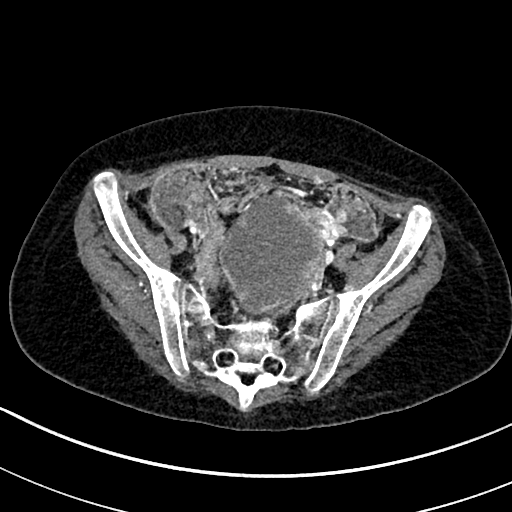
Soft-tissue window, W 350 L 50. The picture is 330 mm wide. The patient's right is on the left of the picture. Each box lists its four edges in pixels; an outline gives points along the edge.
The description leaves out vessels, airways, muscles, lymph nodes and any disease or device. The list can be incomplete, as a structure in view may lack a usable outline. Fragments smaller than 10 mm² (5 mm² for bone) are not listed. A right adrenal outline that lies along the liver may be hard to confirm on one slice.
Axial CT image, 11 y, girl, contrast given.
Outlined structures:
[{"structure": "large bowel", "location": ["outline (219, 224) (224, 224) (224, 230) (216, 251) (216, 260) (219, 268) (219, 284) (215, 289) (213, 289) (207, 284) (205, 280) (201, 267) (200, 256) (204, 245) (209, 237) (216, 230)"], "area": "area 3.8 cm²"},
{"structure": "uterus with cervix", "location": ["outline (277, 190) (285, 191) (332, 216) (344, 211) (343, 225) (347, 236) (325, 241) (323, 265) (304, 296) (289, 312) (273, 317) (265, 313) (252, 314) (240, 306) (224, 273) (220, 250) (230, 226) (259, 198)"], "area": "area 43.7 cm²"},
{"structure": "bone", "location": ["outline (103, 172) (110, 172) (117, 180) (119, 204) (136, 243) (152, 263) (178, 278) (172, 284) (171, 293) (177, 305) (180, 306) (184, 297) (183, 285) (192, 282) (203, 296) (209, 314) (221, 327) (266, 322) (270, 325) (268, 330) (286, 333) (290, 326) (296, 324) (296, 312) (302, 305) (325, 298) (332, 304) (326, 320) (327, 333) (339, 313) (338, 294) (361, 289) (384, 268) (400, 241) (414, 206) (426, 208) (431, 223) (408, 263) (366, 299) (334, 372) (321, 387) (310, 391) (306, 380) (315, 366) (322, 340) (302, 375) (261, 387) (250, 403) (243, 407) (239, 393) (232, 385) (191, 364) (186, 349) (186, 330) (181, 324) (189, 371) (185, 373) (183, 369) (178, 374) (172, 368) (164, 350) (149, 278) (115, 240) (94, 190) (95, 178) with a hole (238, 371) (259, 373) (247, 386) (241, 382)"]},
{"structure": "body surface (skin)", "location": ["outline (229, 106) (283, 106) (345, 116) (418, 152) (448, 173) (479, 210) (510, 273) (510, 346) (497, 362) (473, 381) (405, 411) (331, 427) (263, 432) (234, 431) (142, 413) (71, 387) (34, 364) (18, 344) (12, 330) (8, 307) (10, 279) (32, 223) (65, 170) (94, 144) (134, 126) (177, 114)"]}]